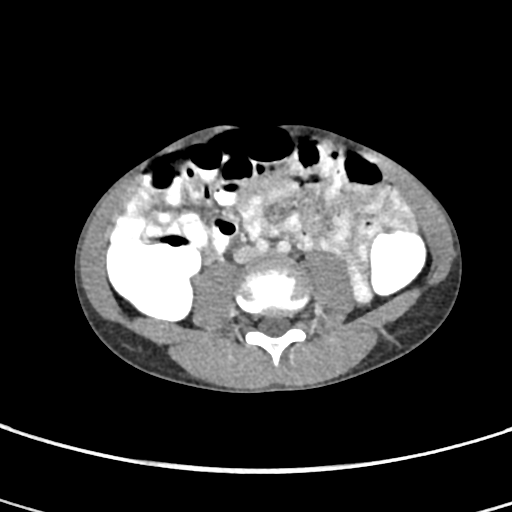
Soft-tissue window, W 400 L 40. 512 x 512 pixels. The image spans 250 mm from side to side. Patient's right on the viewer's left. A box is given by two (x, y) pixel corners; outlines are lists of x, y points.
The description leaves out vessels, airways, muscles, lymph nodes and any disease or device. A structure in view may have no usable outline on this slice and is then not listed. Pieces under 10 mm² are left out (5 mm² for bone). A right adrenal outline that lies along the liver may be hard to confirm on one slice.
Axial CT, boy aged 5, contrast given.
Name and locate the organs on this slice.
The small bowel is at outline (293, 131) (341, 143) (340, 168) (347, 184) (384, 189) (391, 180) (415, 214) (417, 231) (389, 228) (372, 237) (369, 281) (373, 295) (367, 303) (360, 304) (356, 300) (348, 267) (341, 256) (324, 249) (305, 252) (301, 240) (286, 232) (275, 236) (261, 235) (251, 240) (241, 230) (220, 258) (203, 265) (211, 234) (189, 201) (184, 170) (172, 150) (215, 136) (221, 149) (228, 154) (242, 151) (256, 162) (276, 163) (287, 159) (296, 150). The large bowel is at outline (166, 153) (172, 153) (179, 160) (187, 200) (209, 233) (201, 268) (190, 279) (191, 308) (186, 316) (175, 322) (143, 313) (113, 288) (105, 267) (108, 238) (122, 205) (144, 166); (217, 127)-(295, 162); (342, 146)-(386, 187); outline (387, 230) (406, 230) (419, 235) (425, 244) (427, 258) (422, 270) (410, 283) (394, 293) (380, 296) (374, 291) (371, 282) (371, 249) (374, 237). Bone: outline (270, 270) (280, 273) (284, 271) (289, 278) (294, 280) (290, 298) (292, 300) (298, 300) (305, 297) (307, 299) (302, 306) (296, 309) (267, 307) (254, 313) (246, 311) (238, 304) (236, 300) (238, 296) (241, 296) (245, 300) (251, 299) (252, 294) (250, 287) (261, 274); outline (291, 329) (301, 330) (305, 334) (305, 338) (302, 341) (293, 341) (289, 343) (282, 350) (277, 364) (274, 363) (271, 354) (263, 347) (259, 345) (250, 344) (246, 341) (246, 335) (249, 332) (260, 332) (271, 338) (277, 338) (282, 336). Body surface (skin): outline (215, 126) (319, 128) (378, 152) (414, 174) (445, 209) (457, 235) (461, 254) (459, 287) (441, 324) (422, 343) (384, 365) (329, 385) (293, 391) (232, 393) (193, 387) (147, 373) (119, 357) (96, 334) (78, 297) (74, 260) (84, 223) (100, 197) (129, 170) (177, 140).